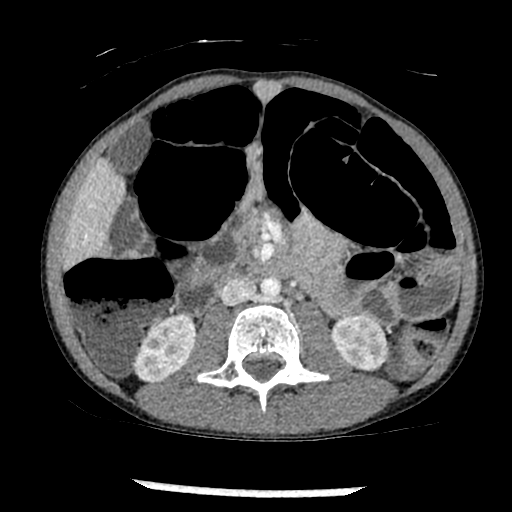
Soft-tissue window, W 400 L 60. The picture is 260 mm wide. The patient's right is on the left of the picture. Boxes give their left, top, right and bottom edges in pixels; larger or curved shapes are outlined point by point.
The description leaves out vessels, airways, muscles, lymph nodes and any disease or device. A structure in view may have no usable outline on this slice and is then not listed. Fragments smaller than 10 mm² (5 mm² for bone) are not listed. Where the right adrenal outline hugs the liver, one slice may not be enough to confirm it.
Axial CT, 8 y, boy, contrast-enhanced.
Outlined structures:
The large intestine is at outline (232, 84) (251, 88) (264, 105) (261, 128) (245, 152) (249, 166) (245, 193) (215, 236) (187, 258) (173, 264) (175, 284) (170, 307) (143, 336) (130, 372) (123, 377) (108, 375) (88, 353) (76, 329) (66, 303) (62, 276) (71, 266) (91, 257) (141, 258) (154, 252) (154, 242) (146, 231) (132, 193) (133, 178) (152, 143) (152, 116) (172, 101); outline (343, 113) (361, 114) (355, 142) (357, 151) (394, 180) (418, 206) (427, 234) (425, 245) (419, 252) (407, 255) (350, 241) (318, 221) (294, 193) (288, 168) (295, 142) (315, 122); outline (433, 317) (444, 317) (449, 323) (448, 333) (439, 353) (415, 379) (407, 382) (395, 380) (386, 370) (388, 349) (393, 335) (406, 322); 103.3 cm². The liver is at outline (100, 158) (104, 159) (115, 173) (122, 176) (125, 182) (123, 194) (107, 221) (100, 247) (91, 255) (63, 268) (66, 236) (74, 203) (86, 176); 9.6 cm². The small intestine is at outline (125, 193) (127, 193) (131, 199) (152, 249) (149, 253) (138, 255) (102, 255) (99, 252) (103, 246) (108, 225) (116, 206); outline (264, 80) (342, 98) (358, 109) (326, 115) (310, 123) (293, 140) (286, 164) (289, 188) (301, 207) (323, 227) (353, 244) (403, 256) (420, 254) (426, 248) (429, 234) (419, 203) (358, 149) (364, 119) (371, 113) (383, 117) (415, 149) (436, 179) (457, 233) (460, 283) (457, 296) (448, 309) (435, 315) (403, 318) (392, 325) (384, 325) (358, 313) (330, 316) (297, 282) (292, 265) (273, 256) (281, 228) (265, 209) (260, 215) (259, 242) (241, 255) (227, 280) (220, 281) (204, 273) (178, 279) (175, 266) (219, 235) (246, 195) (252, 173) (248, 149) (259, 137) (266, 117) (265, 100) (254, 84); 75.8 cm². Gallbladder: left=108, top=119, right=149, bottom=173; 4.1 cm². Right kidney at outline (173, 316) (184, 316) (192, 322) (195, 338) (191, 350) (183, 364) (175, 372) (162, 379) (146, 381) (140, 378) (135, 371) (140, 347) (148, 333) (156, 325); 7.2 cm². Duodenum: left=175, top=275, right=217, bottom=316; left=250, top=262, right=291, bottom=280; 4.8 cm². Left kidney: left=332, top=316, right=386, bottom=370; 6.0 cm². Bones at outline (258, 306) (272, 306) (287, 315) (297, 330) (299, 362) (306, 370) (326, 376) (318, 381) (278, 383) (268, 390) (263, 406) (258, 392) (249, 386) (238, 384) (229, 387) (198, 379) (200, 374) (217, 370) (225, 363) (228, 340) (236, 318) (242, 311) with a hole (255, 349) (273, 349) (281, 353) (286, 361) (283, 370) (265, 382) (250, 379) (241, 369) (241, 359) (247, 352). Skin surface: outline (219, 69) (304, 72) (350, 86) (422, 132) (458, 179) (471, 208) (481, 247) (481, 308) (469, 347) (455, 371) (435, 392) (413, 407) (358, 431) (327, 439) (249, 441) (187, 435) (152, 427) (124, 412) (87, 385) (64, 357) (48, 321) (40, 274) (44, 227) (62, 180) (89, 142) (130, 108) (176, 78).